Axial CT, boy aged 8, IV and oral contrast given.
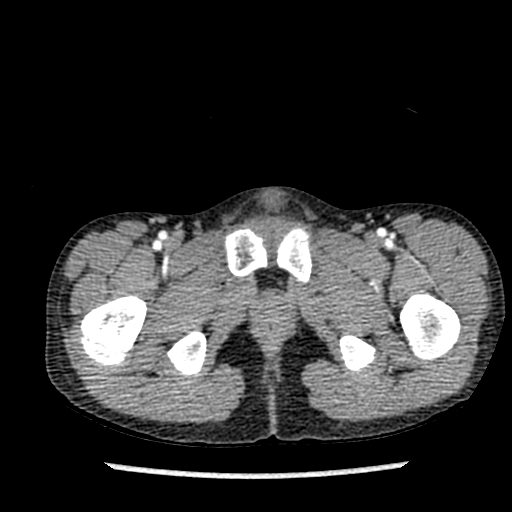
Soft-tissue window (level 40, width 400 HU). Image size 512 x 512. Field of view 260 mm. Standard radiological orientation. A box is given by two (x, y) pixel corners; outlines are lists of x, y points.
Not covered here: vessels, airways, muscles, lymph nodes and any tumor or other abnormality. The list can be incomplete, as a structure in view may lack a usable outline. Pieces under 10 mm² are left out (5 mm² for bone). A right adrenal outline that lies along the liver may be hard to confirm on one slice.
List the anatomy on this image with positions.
Right proximal femur at outline (127, 296) (137, 297) (145, 303) (146, 312) (143, 325) (129, 353) (121, 363) (115, 365) (99, 363) (88, 356) (82, 347) (80, 321) (93, 308); 8.8 cm². Rectum: (257, 298)-(290, 340); 2.9 cm². Left proximal femur at outline (417, 294) (425, 294) (441, 302) (454, 311) (458, 318) (458, 334) (455, 341) (443, 352) (427, 358) (421, 357) (413, 351) (400, 319) (400, 312) (404, 305) (412, 296); 7.2 cm². Other bones: (167, 331)-(206, 375); (226, 229)-(267, 275); (277, 229)-(311, 281); (339, 335)-(375, 370). The skin surface is at outline (266, 186) (291, 187) (344, 208) (405, 202) (436, 204) (456, 211) (478, 229) (497, 262) (505, 308) (489, 359) (470, 393) (425, 423) (386, 437) (342, 443) (263, 441) (240, 447) (165, 443) (100, 419) (68, 401) (53, 385) (46, 368) (46, 297) (54, 264) (73, 234) (88, 222) (110, 214) (196, 212) (245, 190).